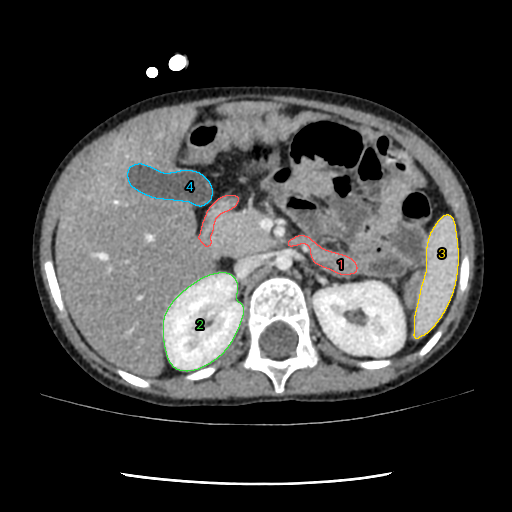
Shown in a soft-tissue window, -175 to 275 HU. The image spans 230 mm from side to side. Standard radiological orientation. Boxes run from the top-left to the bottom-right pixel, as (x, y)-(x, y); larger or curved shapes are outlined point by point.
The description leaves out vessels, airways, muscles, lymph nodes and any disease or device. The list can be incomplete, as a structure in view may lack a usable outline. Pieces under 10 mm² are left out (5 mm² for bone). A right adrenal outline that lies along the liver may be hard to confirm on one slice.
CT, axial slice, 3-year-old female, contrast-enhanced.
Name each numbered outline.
1: duodenum
2: right kidney
3: spleen
4: gallbladder
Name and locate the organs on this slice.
Liver: outline (189, 107) (194, 108) (197, 114) (181, 138) (176, 168) (164, 171) (136, 161) (126, 168) (125, 180) (131, 189) (147, 198) (189, 204) (195, 215) (197, 241) (215, 267) (189, 282) (168, 301) (160, 318) (162, 371) (154, 376) (142, 375) (104, 357) (72, 319) (56, 264) (58, 223) (74, 178) (97, 145) (134, 120); (216, 100)-(287, 116). Gallbladder: (127, 163)-(212, 206). Right kidney: outline (218, 272) (231, 274) (237, 282) (236, 298) (243, 306) (239, 327) (228, 347) (216, 359) (198, 369) (176, 369) (169, 362) (164, 347) (164, 315) (172, 301) (188, 286). Large intestine at outline (299, 110) (329, 114) (386, 133) (395, 145) (412, 157) (425, 180) (425, 187) (412, 187) (400, 175) (385, 171) (380, 157) (359, 130) (325, 117) (306, 121) (287, 141) (280, 144) (256, 143) (249, 152) (229, 149) (220, 153) (211, 164) (177, 162) (188, 131) (198, 122) (266, 113) (292, 114); outline (419, 268) (423, 268) (423, 274) (417, 291) (415, 304) (413, 308) (410, 309) (403, 302) (402, 290) (406, 280). Duodenum at outline (225, 195) (235, 195) (238, 197) (238, 201) (234, 207) (221, 213) (215, 219) (213, 230) (210, 236) (211, 243) (210, 245) (205, 246) (198, 238) (202, 222) (209, 207) (218, 198); outline (298, 235) (307, 236) (322, 248) (351, 258) (356, 264) (356, 271) (350, 274) (340, 274) (315, 263) (311, 257) (310, 249) (306, 244) (301, 243) (292, 246) (288, 245) (288, 241). Pancreas at (208, 209)-(277, 258). Small intestine at outline (320, 119) (335, 121) (358, 132) (376, 154) (384, 173) (399, 177) (411, 189) (427, 194) (432, 212) (425, 226) (422, 263) (395, 277) (360, 274) (359, 265) (342, 238) (314, 237) (303, 232) (267, 196) (259, 178) (245, 173) (244, 159) (256, 145) (283, 145) (304, 124) with a hole (320, 194) (330, 198) (330, 215) (322, 214) (319, 203) (310, 197). Spinal canal: (261, 321)-(297, 358). Left kidney at outline (363, 279) (376, 279) (388, 284) (402, 306) (406, 339) (400, 350) (389, 357) (357, 357) (343, 352) (324, 334) (314, 312) (312, 297) (317, 290). The spleen is at outline (446, 214) (453, 218) (457, 238) (458, 265) (455, 285) (450, 300) (435, 325) (424, 335) (415, 338) (413, 335) (414, 315) (426, 271) (427, 242) (437, 221). Bones: (44, 262)-(62, 309); (119, 371)-(148, 387); (187, 367)-(214, 379); outline (272, 278) (288, 279) (300, 289) (309, 320) (309, 338) (317, 358) (313, 366) (295, 369) (286, 378) (281, 392) (276, 391) (274, 382) (266, 373) (244, 366) (252, 338) (249, 326) (250, 302) (255, 290) with a hole (273, 319) (284, 319) (297, 333) (300, 342) (296, 359) (278, 363) (262, 360) (259, 357) (255, 345) (257, 332) (265, 323); (361, 360)-(389, 369); outline (438, 332) (440, 332) (441, 334) (437, 341) (427, 352) (421, 355) (420, 352) (423, 347); (460, 257)-(469, 290). The skin surface is at outline (222, 86) (309, 88) (363, 98) (409, 120) (453, 163) (471, 193) (479, 217) (483, 276) (479, 300) (467, 328) (435, 364) (391, 390) (359, 399) (165, 407) (110, 389) (88, 374) (65, 350) (45, 315) (33, 267) (36, 217) (56, 169) (84, 136) (121, 110) (167, 92).